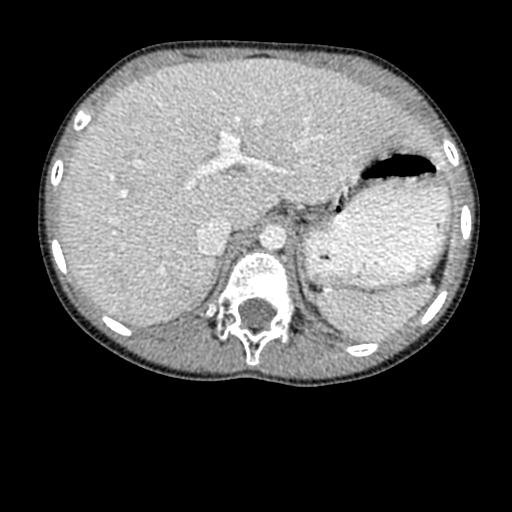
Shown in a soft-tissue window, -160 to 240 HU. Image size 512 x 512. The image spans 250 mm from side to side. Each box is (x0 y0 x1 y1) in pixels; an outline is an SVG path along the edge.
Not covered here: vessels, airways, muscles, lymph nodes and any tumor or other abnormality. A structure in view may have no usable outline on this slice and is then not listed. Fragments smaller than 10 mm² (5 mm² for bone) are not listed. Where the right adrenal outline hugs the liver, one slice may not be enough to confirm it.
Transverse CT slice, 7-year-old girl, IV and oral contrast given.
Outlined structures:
[{"structure": "liver", "location": ["outline M222 59L287 62L365 85L413 117L432 138L442 156L409 143L386 145L367 155L334 190L316 201L277 199L257 221L231 232L212 286L192 309L157 325L120 320L89 300L69 270L59 224V203L66 174L96 114L118 92L141 78L168 68Z"], "area": "area 136.3 cm²"},
{"structure": "vertebral canal", "location": ["(240 297 272 326)"]},
{"structure": "stomach", "location": ["outline M391 146L412 148L426 154L437 164L447 183L452 202L451 219L439 259L424 276L402 283L360 287L314 277L308 265L300 226L286 210L291 206L325 201L361 165Z"], "area": "area 38.5 cm²"},
{"structure": "spleen", "location": ["outline M426 282L432 284L433 289L423 303L393 332L376 340L356 339L344 335L321 312L314 296L317 291L327 286L357 291H380Z"], "area": "area 10.7 cm²"},
{"structure": "bone", "location": ["(51 160 63 184)", "(52 240 66 272)", "(74 111 90 129)", "(103 316 130 335)", "outline M257 253L271 255L284 269L291 313L286 328V340L282 341L277 337L270 339L260 350L257 363L252 365L246 361L245 346L235 334L231 332L225 338L221 337L224 334L220 331L219 319L223 309L219 299L235 266L247 255Z with a hole M256 296L267 299L278 308V313L272 320L269 331L259 329L251 334L238 327L240 318L237 306L246 298Z", "(347 343 377 356)", "(421 291 446 323)", "(443 140 458 165)", "(460 206 471 239)"]},
{"structure": "body surface (skin)", "location": ["outline M183 40L296 42L363 50L383 58L407 74L441 109L461 140L473 171L479 198V236L473 268L461 300L444 327L424 347L380 373L330 385L301 387L257 379L197 381L162 375L127 361L89 336L67 313L48 277L38 237L40 177L49 146L74 103L114 63L140 48Z"]}]